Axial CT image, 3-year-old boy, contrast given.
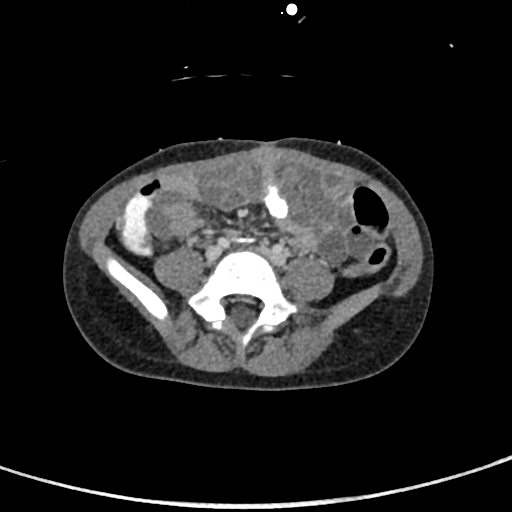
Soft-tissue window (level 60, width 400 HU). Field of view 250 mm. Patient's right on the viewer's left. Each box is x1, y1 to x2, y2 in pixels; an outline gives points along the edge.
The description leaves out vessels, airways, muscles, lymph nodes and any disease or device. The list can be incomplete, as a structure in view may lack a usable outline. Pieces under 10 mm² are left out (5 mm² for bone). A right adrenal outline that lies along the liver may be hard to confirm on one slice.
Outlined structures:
| Organ or tissue | Where |
|---|---|
| Large intestine | outline [155, 177, 163, 181, 163, 186, 146, 213, 147, 222, 152, 233, 153, 253, 149, 256, 144, 256, 130, 251, 119, 240, 116, 223, 120, 212, 131, 196, 145, 182]; outline [377, 242, 383, 242, 387, 244, 390, 248, 389, 259, 381, 269, 373, 273, 358, 276, 343, 275, 342, 271, 346, 265, 363, 261, 370, 252, 372, 247]; x1=352 y1=185 x2=390 y2=238 |
| Small intestine | outline [253, 154, 286, 156, 356, 179, 358, 182, 350, 198, 352, 219, 373, 237, 363, 259, 352, 256, 338, 265, 326, 262, 272, 222, 266, 209, 258, 203, 249, 203, 234, 210, 201, 203, 199, 211, 206, 221, 189, 235, 176, 241, 171, 238, 162, 240, 154, 234, 148, 212, 163, 191, 164, 174]; x1=232 y1=236 x2=257 y2=242 |
| Skeleton | outline [111, 260, 118, 263, 129, 274, 152, 291, 160, 299, 166, 311, 163, 317, 160, 318, 154, 315, 132, 291, 112, 275, 108, 268, 108, 263]; outline [237, 252, 251, 252, 265, 260, 273, 272, 282, 296, 294, 308, 282, 321, 269, 329, 262, 325, 257, 326, 246, 341, 244, 337, 257, 322, 264, 307, 263, 301, 257, 296, 248, 293, 224, 295, 219, 300, 224, 312, 219, 327, 215, 327, 190, 304, 190, 299, 203, 288, 220, 262, 228, 255] |
| Outer skin contour | outline [214, 138, 249, 141, 315, 138, 338, 142, 368, 154, 403, 185, 429, 231, 433, 250, 433, 283, 421, 328, 409, 348, 394, 363, 374, 375, 341, 385, 258, 391, 205, 387, 133, 375, 111, 365, 92, 349, 72, 318, 62, 279, 66, 240, 78, 211, 105, 182, 135, 162, 169, 146] |